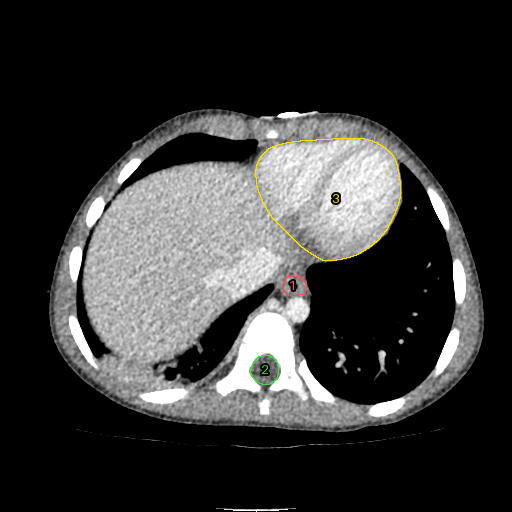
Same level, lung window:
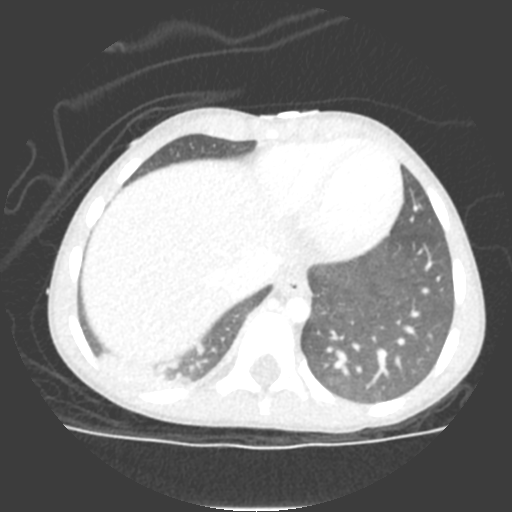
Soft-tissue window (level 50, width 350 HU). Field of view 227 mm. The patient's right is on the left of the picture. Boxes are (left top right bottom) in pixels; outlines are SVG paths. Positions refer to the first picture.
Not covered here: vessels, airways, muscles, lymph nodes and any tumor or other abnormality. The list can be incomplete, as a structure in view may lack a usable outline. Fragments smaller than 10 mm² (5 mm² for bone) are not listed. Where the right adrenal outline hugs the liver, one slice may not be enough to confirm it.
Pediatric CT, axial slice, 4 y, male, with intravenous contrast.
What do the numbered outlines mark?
1: esophagus
2: spinal canal
3: heart
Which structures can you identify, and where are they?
Spinal canal: (250 355 278 384)
Right lung: outline M80 286L83 294L85 309L91 326L100 340L109 350L108 353H105L99 357L95 356L92 352L84 336L82 328L80 326V322L78 320L76 304L77 292Z; outline M189 132H202L231 140L253 139L257 142V150L246 161L220 162L209 160L173 165L150 173L124 186V183L140 164L156 149Z; outline M266 285L272 286L271 292L247 316L228 352L209 373L196 381L187 380L179 375L174 378L168 376L167 371L176 366L178 356L196 345L201 335L217 317L239 300Z
Left lung: outline M402 165L423 187L445 233L451 256L453 318L439 356L424 379L398 397L357 403L327 389L314 376L300 350V331L310 315L312 295L307 272L313 266L354 260L388 234L402 205Z with a hole M379 349L386 351L385 367L388 372H382L374 379L379 369Z with a hole M337 351L346 355V374L333 366Z
Heart: outline M332 138H364L385 147L397 164L400 198L387 229L371 246L350 257L322 260L301 247L271 217L256 186L255 169L260 156L272 146Z
Esophagus: (282 275 306 295)
Liver: outline M198 163L251 168L253 185L263 209L313 261L285 265L273 251L261 250L208 273L204 277L205 283L226 290L231 302L175 355L152 362L132 359L109 346L90 318L84 274L92 237L110 206L130 187L164 170Z
Skeleton: (69 247 81 281); outline M71 316H73L77 320L96 367L93 366L86 359L73 338L69 327V318Z; (86 198 104 226); (118 159 140 182); (141 388 186 403); outline M264 312L281 315L290 327L294 369L301 381L305 399L297 391L291 389H270L279 377L281 368L276 358L268 352L255 358L248 370L259 386L257 391L238 388L222 395L216 388V384L233 369L249 325L256 316Z; (259 399 269 414); (268 131 275 137); outline M303 360L305 361V364L312 376L332 396L334 399L332 402L317 400L312 396L310 389L298 371L300 363Z; (369 398 404 415); (428 190 448 229); (435 329 459 374); (453 260 466 303)
Outer skin contour: outline M200 110H228L258 116L288 112L352 114L380 124L408 147L448 200L467 243L479 283L483 308L481 342L471 365L456 384L432 403L397 421L332 433L198 425L159 419L113 401L73 370L58 349L50 324L52 277L72 220L96 183L134 144L164 123Z